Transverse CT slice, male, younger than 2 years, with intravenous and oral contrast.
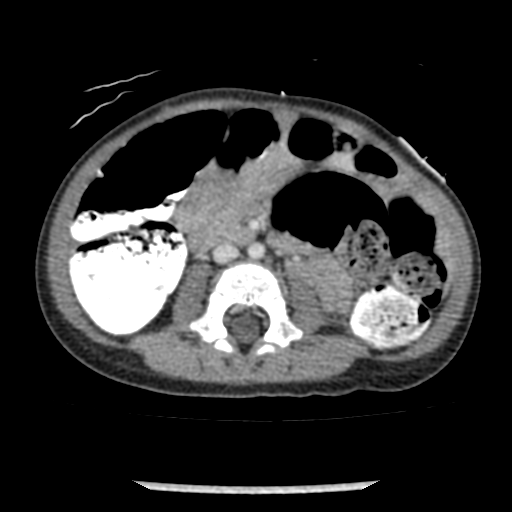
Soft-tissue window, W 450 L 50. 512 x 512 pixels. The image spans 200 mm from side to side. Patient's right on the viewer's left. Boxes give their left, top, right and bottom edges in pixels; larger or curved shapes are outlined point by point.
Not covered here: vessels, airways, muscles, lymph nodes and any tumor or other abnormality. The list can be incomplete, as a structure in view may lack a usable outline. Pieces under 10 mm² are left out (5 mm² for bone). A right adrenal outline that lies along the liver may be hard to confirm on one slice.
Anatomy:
Small intestine at outline (243, 106) (293, 110) (334, 124) (384, 150) (441, 212) (453, 246) (453, 273) (450, 260) (439, 248) (440, 221) (423, 200) (408, 191) (384, 195) (365, 177) (335, 166) (308, 168) (282, 181) (266, 199) (261, 215) (252, 216) (246, 222) (255, 237) (245, 246) (224, 242) (205, 253) (193, 253) (186, 233) (174, 218) (175, 210) (199, 175) (219, 154) (228, 137) (232, 113); outline (268, 230) (282, 238) (327, 255) (339, 266) (346, 275) (351, 287) (350, 307) (347, 313) (330, 312) (321, 306) (308, 259) (303, 255) (287, 255) (268, 246) (265, 239); about 28.7 cm² on this slice. The large intestine is at outline (212, 106) (227, 112) (227, 132) (213, 159) (196, 175) (171, 213) (171, 219) (182, 232) (187, 246) (181, 278) (163, 308) (146, 325) (124, 334) (103, 331) (86, 315) (70, 282) (70, 222) (76, 203) (97, 168) (132, 134) (170, 116); outline (320, 168) (356, 176) (373, 186) (383, 198) (408, 194) (434, 215) (438, 228) (436, 248) (449, 265) (449, 289) (428, 328) (410, 343) (379, 349) (356, 338) (349, 326) (353, 287) (342, 266) (324, 251) (286, 237) (268, 223) (265, 209) (271, 196) (294, 176); about 62.8 cm² on this slice. Skeleton: outline (248, 262) (257, 263) (273, 274) (284, 301) (287, 319) (302, 333) (299, 338) (292, 339) (284, 347) (267, 342) (264, 340) (270, 326) (267, 311) (257, 304) (233, 303) (222, 316) (227, 333) (224, 339) (232, 348) (227, 352) (217, 349) (214, 340) (205, 341) (190, 324) (206, 313) (210, 296) (222, 272) (236, 264). Outer skin contour at outline (214, 88) (293, 94) (356, 110) (406, 142) (453, 190) (477, 239) (480, 285) (468, 331) (456, 353) (436, 374) (418, 385) (395, 392) (245, 399) (187, 397) (157, 393) (110, 379) (80, 362) (58, 341) (38, 300) (35, 261) (44, 218) (60, 184) (93, 145) (133, 116) (175, 96).